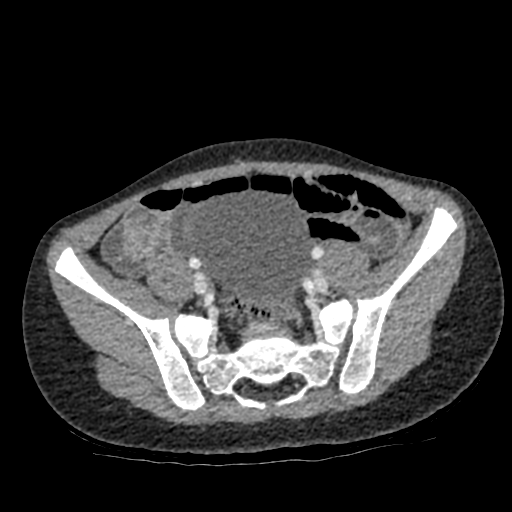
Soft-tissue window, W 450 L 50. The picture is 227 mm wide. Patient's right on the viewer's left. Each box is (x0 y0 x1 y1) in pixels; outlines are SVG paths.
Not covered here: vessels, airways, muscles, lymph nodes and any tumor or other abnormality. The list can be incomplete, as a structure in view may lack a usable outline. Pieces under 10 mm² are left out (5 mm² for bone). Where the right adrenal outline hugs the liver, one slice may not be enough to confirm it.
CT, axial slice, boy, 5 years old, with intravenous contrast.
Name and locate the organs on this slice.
Small intestine: outline M253 171L296 176L332 172L360 175L385 189L406 209L411 219L407 240L396 253L383 259L371 257L353 243H315L308 232L307 216L291 195L251 189L215 195L190 209L184 225L193 254L186 260L162 256L136 277L123 275L103 260L99 249L103 236L144 194L157 188L200 185Z. Urinary bladder: outline M245 192L292 198L295 207L305 217L306 236L312 244L311 268L291 292L277 300L246 297L223 284L202 264L188 234V219L198 206L215 198Z. Large intestine at outline M225 290H229L241 298L252 302L277 303L291 295L295 296L296 301L290 315L281 321L256 322L237 320L229 317L224 309L223 293Z. The bones are at outline M67 247L72 249L93 280L111 296L145 318L168 319L171 338L203 397L204 402L199 407L184 409L169 396L151 348L135 322L116 307L97 298L55 270L56 262Z; outline M344 299L352 307V317L343 339L335 345L339 351L331 374L324 384L309 386L301 398L280 405L277 403L296 395L308 384L302 373L289 371L269 383L241 376L231 385L232 393H215L206 387L205 377L198 369L197 363L206 357L192 356L174 330L175 320L181 314L212 322L217 338L215 345L221 355L236 352L251 338L263 333L278 337L283 331L295 344L311 346L316 342L318 311Z; (234 394 265 408); outline M436 208L446 210L457 226L442 246L395 293L382 323L373 374L363 389L347 393L340 388V375L352 343V328L358 310L357 300L379 296L393 284L419 250Z. The skin surface is at outline M261 138H287L320 144L375 166L444 183L469 201L491 239L503 286L501 324L483 367L461 394L432 415L395 433L350 444L244 455L199 456L120 447L79 431L64 420L42 394L24 346V291L40 241L61 219L110 196L183 154L213 144Z.